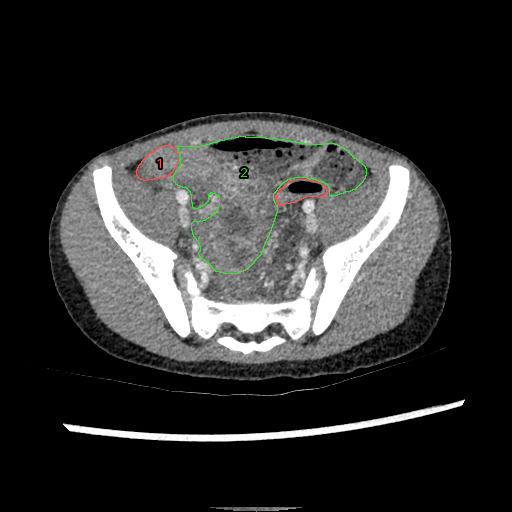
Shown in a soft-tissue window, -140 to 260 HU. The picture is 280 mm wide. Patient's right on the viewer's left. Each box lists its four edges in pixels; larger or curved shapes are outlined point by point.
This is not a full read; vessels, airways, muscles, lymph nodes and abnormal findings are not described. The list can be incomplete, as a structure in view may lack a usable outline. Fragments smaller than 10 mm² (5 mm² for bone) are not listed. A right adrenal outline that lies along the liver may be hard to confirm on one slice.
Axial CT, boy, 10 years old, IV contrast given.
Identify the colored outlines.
1: large intestine
2: small intestine
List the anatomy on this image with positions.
Small intestine at outline (238, 136) (307, 144) (334, 143) (361, 162) (366, 168) (366, 175) (355, 189) (332, 196) (328, 186) (315, 179) (295, 177) (285, 181) (273, 194) (277, 212) (261, 254) (247, 269) (223, 273) (213, 270) (199, 256) (200, 247) (191, 230) (193, 221) (204, 220) (217, 210) (218, 196) (211, 192) (208, 201) (195, 209) (190, 192) (175, 184) (172, 176) (180, 164) (178, 146) (200, 146). Large intestine: left=136, top=145, right=178, bottom=180; left=275, top=179, right=327, bottom=205. The rectum is at left=290, top=239, right=298, bottom=251. Skeleton: outline (105, 165) (111, 168) (112, 189) (125, 216) (143, 235) (176, 255) (171, 273) (190, 323) (192, 296) (187, 290) (186, 272) (191, 273) (199, 295) (207, 300) (225, 304) (279, 304) (301, 297) (313, 268) (318, 285) (309, 299) (311, 319) (307, 330) (295, 339) (278, 321) (251, 333) (223, 321) (207, 338) (191, 324) (189, 333) (181, 336) (103, 221) (93, 172); outline (228, 336) (242, 343) (255, 342) (259, 344) (273, 336) (282, 338) (284, 341) (275, 345) (267, 351) (263, 352) (253, 350) (245, 354) (241, 351) (231, 350) (218, 342) (219, 338); outline (392, 165) (400, 165) (409, 172) (407, 196) (399, 219) (362, 263) (327, 327) (316, 334) (312, 326) (327, 274) (323, 255) (329, 247) (356, 235) (373, 218) (386, 196) (390, 181) (389, 168). The outer skin contour is at outline (233, 112) (289, 114) (347, 130) (399, 152) (427, 177) (441, 198) (447, 215) (451, 268) (441, 315) (422, 346) (403, 357) (346, 374) (307, 379) (234, 381) (180, 375) (123, 361) (99, 348) (80, 330) (56, 289) (48, 249) (52, 216) (69, 181) (88, 161) (111, 148) (189, 119).